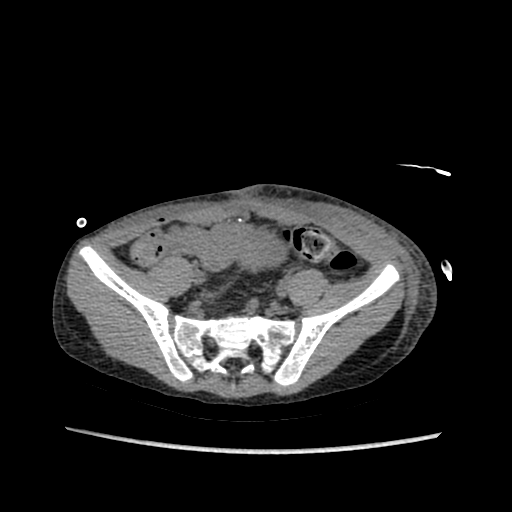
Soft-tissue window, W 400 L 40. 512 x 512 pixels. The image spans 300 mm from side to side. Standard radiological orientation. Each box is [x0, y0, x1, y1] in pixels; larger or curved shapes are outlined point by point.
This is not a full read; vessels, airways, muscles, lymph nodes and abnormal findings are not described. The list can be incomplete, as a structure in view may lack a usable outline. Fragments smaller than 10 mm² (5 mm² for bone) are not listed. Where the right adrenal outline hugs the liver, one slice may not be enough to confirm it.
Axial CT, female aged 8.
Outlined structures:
[{"structure": "small intestine", "location": ["outline 219,221 240,222 273,231 287,250 286,259 277,266 254,272 241,265 216,271 203,266 191,256 178,253 169,254 150,266 140,265 130,256 130,247 135,240 153,228 195,226 207,229"]},
{"structure": "large intestine", "location": ["outline 294,225 308,225 320,228 352,251 359,258 361,262 360,266 349,271 335,271 322,262 307,260 295,254 286,245 281,235 281,231 284,228"]},
{"structure": "bones", "location": ["outline 88,246 132,289 166,308 168,333 173,341 177,356 191,373 189,378 181,380 174,375 141,312 95,275 80,253 83,248", "outline 176,316 201,321 250,319 256,316 267,320 291,321 294,323 293,339 281,348 277,360 269,366 271,368 269,370 262,365 265,360 263,347 252,338 246,347 249,359 226,355 218,362 225,370 224,373 210,368 200,371 183,354 174,339 with a hole 204,336 213,337 220,347 220,354 210,363 206,363 201,354 201,338", "[242, 365, 253, 372]", "outline 389,264 397,272 398,278 383,293 336,320 325,331 294,382 283,385 276,381 276,373 290,354 300,334 302,319 326,314 344,306 365,291"]},
{"structure": "skin surface", "location": ["outline 256,184 283,184 333,196 378,216 416,245 433,273 437,301 429,324 398,363 373,381 353,389 294,403 242,407 173,397 146,389 101,373 62,348 52,323 54,287 65,256 82,234 154,204"]}]